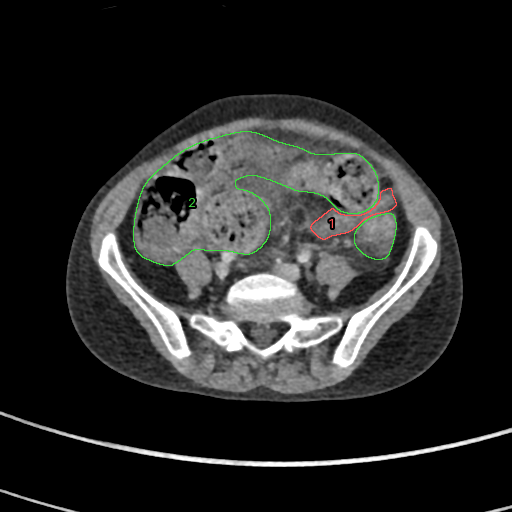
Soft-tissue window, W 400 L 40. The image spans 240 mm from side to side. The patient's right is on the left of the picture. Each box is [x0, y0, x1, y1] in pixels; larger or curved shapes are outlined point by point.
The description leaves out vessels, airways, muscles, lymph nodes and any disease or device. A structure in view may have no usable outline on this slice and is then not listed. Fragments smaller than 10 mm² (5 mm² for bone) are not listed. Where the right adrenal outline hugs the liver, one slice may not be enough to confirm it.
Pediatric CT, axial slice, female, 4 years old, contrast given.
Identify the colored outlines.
1: small intestine
2: large intestine
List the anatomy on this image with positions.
| Organ or tissue | Where |
|---|---|
| Small intestine | outline 387,188 391,188 396,202 396,205 392,209 373,214 365,218 352,230 345,233 332,235 325,239 318,237 311,230 311,224 331,208 345,215 360,215 369,211 378,202 380,198 380,192 |
| Large intestine | outline 240,131 256,132 315,154 359,154 377,176 376,201 365,211 347,213 317,193 294,190 263,177 247,175 235,181 236,187 258,196 270,214 269,234 260,248 249,254 195,249 172,265 142,257 134,247 133,226 138,199 147,180 184,149 210,138; outline 385,213 391,213 395,218 395,235 389,254 385,258 374,259 366,256 356,247 354,243 354,233 356,229 367,219 |
| Bones | outline 109,234 113,235 121,262 133,281 149,296 171,310 177,317 189,351 188,355 179,358 169,350 158,328 147,313 132,295 100,265 98,260 102,242; outline 194,314 212,318 220,323 232,322 240,330 244,338 259,350 265,350 272,346 289,331 291,324 283,319 285,316 295,315 302,320 309,320 335,315 340,316 342,320 338,331 316,343 298,347 293,345 291,350 288,350 283,345 263,357 259,354 253,354 245,345 236,350 228,350 226,345 217,342 191,324 190,318; outline 258,275 269,275 284,280 294,289 293,294 284,297 279,296 271,299 263,298 261,300 251,300 243,298 241,299 236,297 231,302 228,300 229,293 233,286 246,278; outline 419,227 426,229 436,243 436,252 430,264 373,323 360,344 353,361 344,367 334,362 334,355 351,318 383,297 397,281 406,265 414,244 416,230 |
| Skin surface | outline 251,93 310,96 357,116 388,140 412,165 435,194 449,219 459,249 462,274 457,324 439,357 421,374 389,392 352,401 273,404 224,401 163,389 132,379 106,365 90,351 74,327 67,303 66,271 76,228 94,195 144,145 185,115 216,99 |